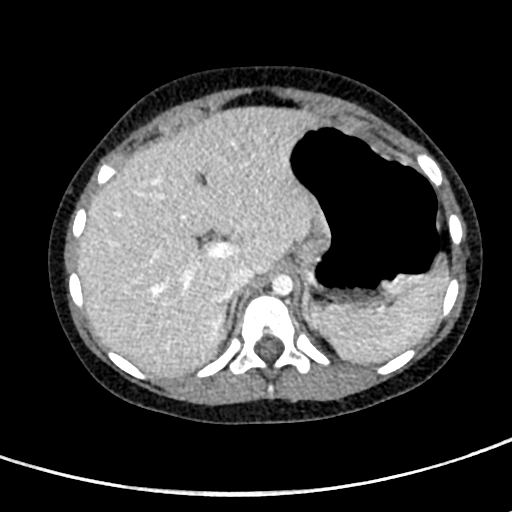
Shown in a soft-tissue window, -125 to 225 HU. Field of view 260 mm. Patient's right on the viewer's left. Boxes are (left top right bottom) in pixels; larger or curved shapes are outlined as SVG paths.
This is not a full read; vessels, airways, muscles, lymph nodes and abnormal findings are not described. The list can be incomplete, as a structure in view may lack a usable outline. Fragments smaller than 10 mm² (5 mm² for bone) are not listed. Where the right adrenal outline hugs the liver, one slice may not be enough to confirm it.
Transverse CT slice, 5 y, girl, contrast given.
Outlined structures:
- Liver: outline M252 106L307 111L319 120L293 140L287 153V167L292 178L314 205L311 226L296 247L244 286L234 289L227 301L212 305L203 312L198 324L199 335L218 348L207 363L191 371L168 376L142 371L100 338L84 303L78 255L92 204L123 163L143 146L216 112Z; 108.1 cm²
- Right kidney: outline M221 305H224L226 307L224 334L219 342L213 343L207 341L202 336L200 325L204 316L209 310Z; 2.0 cm²
- Right adrenal gland: outline M238 292L230 329L227 333L226 328L231 304L234 296Z
- Spinal canal: outline M266 335H271L278 338L284 345V349L281 354L272 362H267L263 360L254 351V346L257 341Z
- Stomach: outline M324 123L357 130L412 162L431 181L439 197L442 245L431 271L383 305H353L339 301L319 291L310 277V264L324 242L325 228L317 200L294 176L289 157L294 143L306 130Z; 50.9 cm²
- Pancreas: outline M317 220H319L322 225V241L309 260L308 266L306 268H303L300 264L299 259L300 250L310 236L313 226Z; 1.5 cm²
- Left adrenal gland: (302 288 309 314)
- Left kidney: (305 306 317 330)
- Spleen: outline M441 254L445 256L448 271L443 300L435 321L411 348L386 361L361 364L343 359L322 336L316 305L386 308L426 281Z; 17.4 cm²
- Bones: (70 276 81 303); (74 212 85 234); (99 166 112 181); (111 354 140 376); outline M262 296L274 297L284 305L294 336L305 337L325 357V361L322 363L311 360L305 371H301L292 364L279 365L277 362L284 350V344L268 327H265L253 347L255 354L262 362L259 367L236 373L227 364L212 374L202 375L201 371L219 358L232 342L242 341V325L246 310L252 301Z; (381 352 411 373); (419 156 441 182); (444 282 457 311); (450 217 461 240)
- Skin surface: outline M244 65L320 68L366 84L406 112L443 152L462 180L473 204L481 235L479 294L473 315L455 351L436 373L417 387L366 409L328 419L292 423H202L145 409L116 396L89 373L68 341L50 291L48 245L56 211L74 174L116 121L153 89L193 72Z